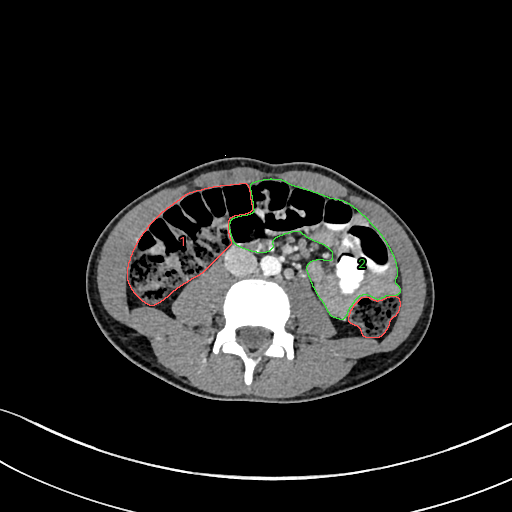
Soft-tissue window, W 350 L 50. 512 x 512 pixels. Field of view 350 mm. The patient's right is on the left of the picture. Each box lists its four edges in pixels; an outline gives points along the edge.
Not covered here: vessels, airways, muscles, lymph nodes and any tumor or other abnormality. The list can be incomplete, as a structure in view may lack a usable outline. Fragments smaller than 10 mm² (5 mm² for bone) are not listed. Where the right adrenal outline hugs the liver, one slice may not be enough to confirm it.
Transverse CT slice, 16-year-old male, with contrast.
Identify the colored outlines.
1: large bowel
2: small bowel
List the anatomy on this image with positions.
| Label | Position |
|---|---|
| Small bowel | outline (270, 178) (343, 200) (364, 215) (382, 235) (394, 256) (397, 267) (395, 282) (400, 292) (379, 299) (360, 295) (346, 316) (339, 319) (329, 314) (306, 270) (312, 260) (332, 258) (332, 252) (326, 246) (299, 231) (276, 237) (273, 247) (266, 252) (236, 245) (230, 234) (230, 220) (254, 210) (250, 184) |
| Large bowel | outline (239, 183) (246, 183) (249, 187) (252, 210) (229, 219) (231, 244) (202, 273) (160, 302) (149, 305) (142, 301) (128, 283) (127, 267) (132, 251) (148, 225) (189, 192); outline (366, 296) (377, 301) (389, 296) (396, 296) (400, 301) (398, 312) (390, 320) (385, 332) (379, 337) (363, 336) (360, 329) (348, 321) (348, 316) (353, 305) (361, 297) |
| Bone | outline (246, 279) (272, 282) (282, 289) (289, 304) (289, 315) (284, 330) (293, 337) (293, 357) (289, 359) (285, 350) (281, 357) (266, 354) (274, 336) (274, 332) (270, 329) (259, 325) (243, 325) (235, 329) (235, 342) (246, 356) (255, 362) (249, 384) (244, 380) (245, 363) (239, 355) (225, 352) (221, 346) (217, 353) (213, 351) (216, 337) (226, 324) (223, 306) (227, 293) (235, 283) |
| Body surface (skin) | outline (223, 158) (250, 158) (272, 164) (318, 164) (370, 192) (397, 214) (421, 246) (433, 281) (431, 319) (419, 344) (407, 358) (372, 381) (318, 399) (295, 403) (224, 401) (201, 397) (167, 383) (130, 361) (107, 339) (94, 319) (86, 293) (88, 260) (98, 237) (123, 208) (147, 191) (196, 166) |